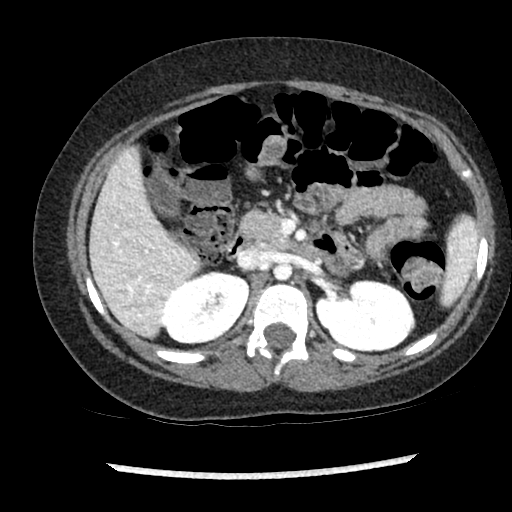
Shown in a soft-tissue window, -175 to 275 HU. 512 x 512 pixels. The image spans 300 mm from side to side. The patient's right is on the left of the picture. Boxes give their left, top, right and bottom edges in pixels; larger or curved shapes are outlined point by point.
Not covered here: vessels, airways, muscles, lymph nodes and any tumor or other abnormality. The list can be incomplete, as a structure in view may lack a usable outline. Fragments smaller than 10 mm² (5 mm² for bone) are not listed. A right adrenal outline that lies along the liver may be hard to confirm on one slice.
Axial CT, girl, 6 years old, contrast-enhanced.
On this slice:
Spinal canal at outline (275, 322) (286, 324) (292, 329) (294, 333) (293, 340) (290, 344) (285, 347) (275, 348) (271, 346) (264, 337) (264, 328) (268, 324). Liver: outline (129, 148) (137, 152) (143, 196) (150, 213) (176, 243) (194, 253) (200, 262) (194, 272) (167, 294) (160, 311) (158, 331) (149, 337) (129, 330) (112, 312) (96, 283) (89, 255) (90, 230) (102, 188) (117, 157). Gallbladder at outline (155, 165) (158, 165) (172, 179) (178, 188) (180, 200) (179, 214) (175, 218) (169, 219) (159, 215) (146, 199) (146, 192). Spleen: outline (461, 213) (470, 214) (478, 221) (480, 228) (479, 249) (473, 271) (461, 297) (452, 306) (444, 308) (439, 302) (439, 293) (447, 269) (446, 236) (451, 223). The pancreas is at outline (252, 209) (279, 215) (281, 217) (279, 228) (281, 232) (291, 240) (291, 246) (285, 250) (277, 250) (257, 246) (248, 242) (240, 232) (239, 223) (244, 214). Duodenum: outline (238, 231) (246, 242) (246, 244) (237, 252) (232, 259) (228, 259) (226, 257) (226, 250) (234, 239) (236, 232). Small intestine at outline (323, 147) (345, 155) (353, 168) (380, 170) (389, 183) (405, 186) (423, 197) (429, 205) (427, 232) (418, 238) (395, 239) (387, 250) (384, 263) (370, 265) (349, 277) (331, 273) (319, 256) (310, 258) (303, 253) (300, 247) (308, 234) (308, 227) (292, 200) (289, 172) (302, 153). The large intestine is at outline (298, 89) (314, 90) (401, 118) (435, 143) (438, 149) (436, 160) (416, 169) (408, 179) (396, 179) (375, 164) (354, 165) (344, 152) (319, 145) (300, 151) (289, 167) (272, 166) (261, 181) (251, 182) (244, 177) (240, 161) (231, 159) (226, 166) (232, 185) (235, 228) (221, 260) (216, 264) (203, 260) (170, 232) (184, 220) (188, 210) (188, 201) (182, 197) (177, 183) (158, 162) (153, 164) (147, 177) (142, 174) (142, 164) (150, 154) (149, 136) (173, 124) (179, 113) (227, 94) (237, 94) (260, 105) (266, 112) (274, 93); outline (426, 239) (433, 239) (440, 245) (445, 256) (445, 264) (440, 283) (432, 297) (424, 303) (417, 303) (410, 299) (400, 287) (390, 264) (389, 251) (392, 245) (400, 240) (420, 241). Right kidney: outline (210, 271) (231, 274) (247, 282) (249, 294) (243, 310) (232, 325) (214, 339) (182, 342) (172, 338) (161, 318) (168, 297) (179, 285). Left kidney at outline (358, 280) (387, 284) (406, 298) (413, 314) (413, 328) (396, 345) (375, 351) (354, 349) (337, 342) (320, 322) (316, 311) (317, 301) (320, 298) (350, 300) (350, 286). The skeleton is at left=87, top=280, right=103, bottom=311; outline (161, 350) (172, 352) (196, 353) (200, 354) (202, 358) (192, 363) (179, 363) (161, 357) (158, 354); outline (277, 285) (291, 286) (301, 292) (305, 299) (307, 305) (307, 330) (304, 339) (307, 357) (305, 359) (291, 359) (282, 363) (282, 357) (292, 348) (296, 334) (287, 324) (280, 321) (267, 325) (263, 330) (266, 341) (265, 348) (269, 356) (263, 355) (257, 348) (252, 355) (248, 354) (248, 342) (254, 329) (254, 311) (258, 300) (267, 288); left=334, top=349, right=354, bottom=361; left=407, top=335, right=435, bottom=354; left=464, top=171, right=469, bottom=175; outline (483, 239) (487, 244) (487, 259) (484, 270) (479, 276) (476, 270) (476, 264) (480, 243). Outer skin contour: outline (249, 36) (338, 40) (401, 58) (432, 76) (459, 102) (489, 153) (510, 213) (510, 296) (476, 353) (440, 386) (417, 399) (380, 409) (336, 415) (271, 415) (213, 421) (163, 419) (130, 407) (99, 386) (64, 346) (46, 315) (33, 267) (36, 207) (53, 163) (79, 122) (115, 83) (143, 64) (187, 46).